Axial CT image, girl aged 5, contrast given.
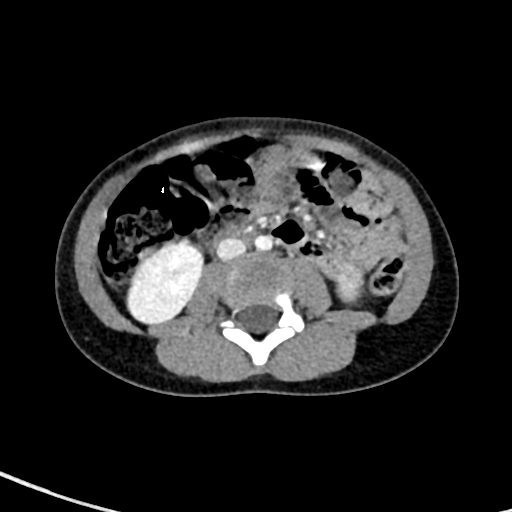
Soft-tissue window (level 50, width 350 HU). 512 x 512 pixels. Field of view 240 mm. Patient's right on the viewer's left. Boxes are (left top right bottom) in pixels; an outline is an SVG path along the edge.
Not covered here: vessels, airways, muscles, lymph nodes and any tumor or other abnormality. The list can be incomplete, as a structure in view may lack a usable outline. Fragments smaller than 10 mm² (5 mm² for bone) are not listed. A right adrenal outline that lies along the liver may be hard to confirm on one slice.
On this slice:
- Large intestine: outline M184 153L191 158L193 175L213 201L214 210L209 222L197 233L154 251L136 267L124 285L108 283L98 270L96 247L114 200L135 176Z; (220 137 257 159); (367 254 407 297)
- Right kidney: outline M179 242L194 246L201 254L202 264L197 285L184 306L172 317L158 322L140 321L128 306L132 278L138 268L151 256Z
- Small intestine: outline M263 139L323 146L368 167L401 216L407 251L381 255L365 277L343 271L330 278L270 236L269 230L282 218L278 213L257 217L239 234L225 236L210 248L202 244L198 235L212 222L216 203L194 172V155L215 145L232 158L244 161L257 150Z
- Left kidney: (336 274 363 302)
- Skeleton: outline M282 294L287 295L291 309L300 317L303 327L300 331L295 330L292 336L281 341L272 348L268 353L265 362L258 365L254 363L249 352L223 334L224 329L227 327L222 325V323L230 321L234 328L246 333L255 342H262L268 335L280 327L279 321L284 311L276 301V298L278 295Z
- Outer skin contour: outline M241 115L297 117L346 128L393 154L423 185L449 235L457 263L459 292L455 317L446 338L419 366L381 385L341 394L254 393L189 397L159 393L123 381L88 359L70 338L56 301L55 259L66 218L87 185L115 159L160 134L202 120Z